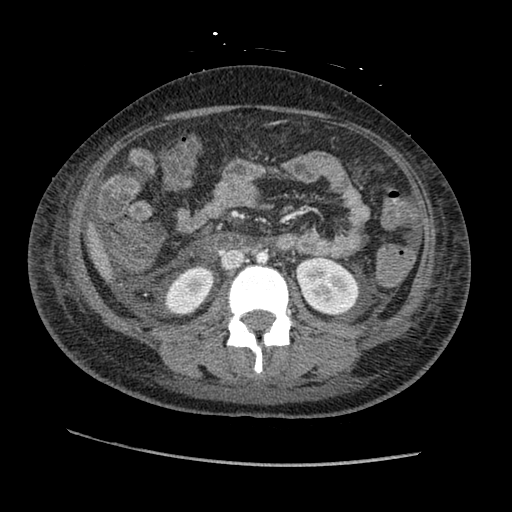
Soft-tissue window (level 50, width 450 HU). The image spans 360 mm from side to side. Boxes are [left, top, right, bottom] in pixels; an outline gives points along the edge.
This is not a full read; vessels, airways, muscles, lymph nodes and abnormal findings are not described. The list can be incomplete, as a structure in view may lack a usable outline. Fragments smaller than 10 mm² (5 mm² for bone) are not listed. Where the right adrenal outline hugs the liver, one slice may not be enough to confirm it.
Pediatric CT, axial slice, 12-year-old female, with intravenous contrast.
Structures:
- Liver: outline 88,220 92,222 107,257 111,272 111,279 108,282 101,276 90,255 86,236 86,226
- Small intestine: outline 120,172 131,172 139,178 140,187 133,199 135,201 142,199 149,204 151,213 148,217 144,219 134,219 127,213 124,213 116,220 107,220 102,216 98,206 100,191 110,177; outline 133,148 145,148 154,157 156,162 156,169 152,177 147,177 143,175 129,164 128,155; outline 236,158 273,169 273,173 254,180 261,195 260,201 268,205 263,207 235,206 210,219 196,230 190,233 181,233 176,226 176,212 180,208 185,208 192,215 205,205 212,197 225,165; outline 313,150 335,156 369,206 370,212 365,220 365,242 351,255 313,255 293,248 282,251 276,245 276,238 283,233 310,231 331,237 337,235 346,224 347,215 344,207 322,179 317,178 309,183 298,181 282,168 283,164
- Large intestine: outline 154,217 163,218 166,224 165,236 158,257 152,265 146,268 134,269 129,267 115,256 110,247 109,235 111,228 114,224 122,220 143,222; outline 181,135 191,135 197,139 200,147 199,157 192,174 190,189 184,193 170,193 167,192 163,186 163,172 158,154; outline 390,242 405,246 412,250 416,255 415,263 410,272 406,278 395,287 386,287 382,285 378,281 376,272 375,262 377,250 381,245; outline 383,185 393,186 414,200 419,209 419,215 414,222 406,227 396,230 387,229 382,225 380,187
- Right kidney: outline 197,266 207,268 212,274 212,284 207,295 199,306 191,313 178,313 170,310 166,304 166,296 169,287 179,275 190,268
- Duodenum: outline 225,231 243,232 255,235 261,240 261,244 259,248 256,250 233,248 217,251 212,245 212,239 215,234
- Left kidney: outline 310,258 329,259 345,268 352,275 358,286 358,294 353,304 346,311 336,314 324,313 306,301 296,278 296,268 299,263
- Bones: outline 246,268 269,268 276,271 284,280 287,289 285,314 290,323 289,343 279,346 267,345 264,342 264,334 270,330 276,319 275,315 266,309 253,309 238,318 254,335 261,351 262,365 259,372 254,369 256,353 252,349 228,344 229,325 235,315 229,303 230,289 233,281
- Skin surface: outline 242,64 275,66 308,74 330,82 376,108 408,134 434,162 453,191 465,222 471,275 465,307 453,335 416,381 391,397 352,413 322,419 224,417 183,413 140,401 97,380 75,364 49,334 34,303 28,278 28,242 32,222 46,188 72,153 114,115 155,88 201,70